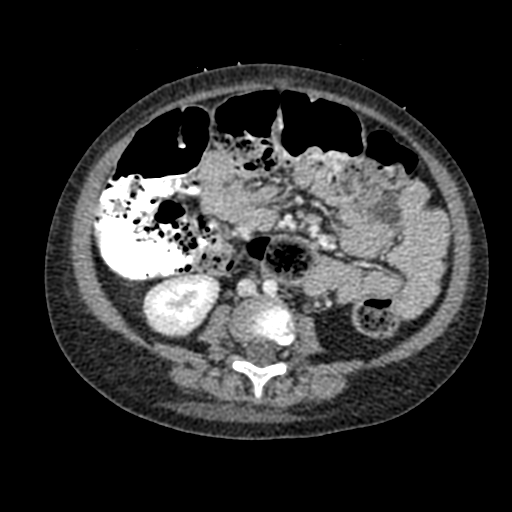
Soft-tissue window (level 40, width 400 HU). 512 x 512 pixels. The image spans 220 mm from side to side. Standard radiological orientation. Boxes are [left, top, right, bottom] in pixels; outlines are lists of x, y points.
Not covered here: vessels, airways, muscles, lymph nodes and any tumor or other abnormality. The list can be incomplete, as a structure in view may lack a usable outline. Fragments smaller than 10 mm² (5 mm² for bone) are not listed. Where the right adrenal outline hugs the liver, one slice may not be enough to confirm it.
CT, axial slice, girl, younger than 2 years, with intravenous contrast.
Anatomy:
| Organ or tissue | Where |
|---|---|
| Small intestine | outline 210,150 225,154 234,174 251,193 268,184 273,184 278,188 277,195 256,207 257,209 270,208 277,212 275,223 269,230 238,227 212,213 203,212 201,197 204,186 199,172; outline 296,162 321,170 325,184 333,190 339,187 350,170 387,192 401,190 416,180 425,184 431,196 421,209 445,211 449,241 441,289 420,314 406,319 394,313 397,297 392,292 365,293 347,303 336,299 334,287 310,295 304,292 303,283 315,270 322,254 360,270 378,272 400,283 409,280 385,254 365,257 341,247 344,224 338,208 294,182 292,168 |
| Large intestine | outline 270,87 321,94 351,104 362,112 370,128 387,126 415,148 422,161 418,172 407,185 393,190 385,189 351,166 338,184 331,187 326,180 325,169 305,159 283,165 261,178 243,177 224,150 211,147 204,154 197,172 202,187 199,208 202,214 227,227 231,245 239,258 236,267 222,275 194,270 151,279 129,279 116,273 98,248 93,230 94,214 99,190 131,133 173,106 197,103 211,109 231,94; outline 261,233 290,234 315,241 318,248 317,261 300,283 279,282 266,274 257,263 252,262 243,254 241,249 243,241 249,236; [352, 295, 401, 339] |
| Right kidney | outline 191,275 209,276 217,280 219,284 217,297 208,313 191,331 183,335 171,335 151,327 144,313 144,300 148,292 157,284 167,280 |
| Skeleton | outline 236,360 249,362 259,368 264,368 279,363 284,364 286,367 285,371 282,374 276,374 271,376 262,385 261,392 259,396 257,396 255,392 255,386 251,378 243,371 238,371 233,367 232,365; [251, 307, 293, 344] |
| Outer skin contour | outline 249,63 320,70 357,82 385,96 436,137 460,168 473,193 488,250 488,287 479,331 466,357 451,376 425,400 395,418 366,427 291,439 226,439 179,431 134,415 104,397 74,369 56,340 45,297 46,245 56,205 81,157 116,118 157,88 197,72 |